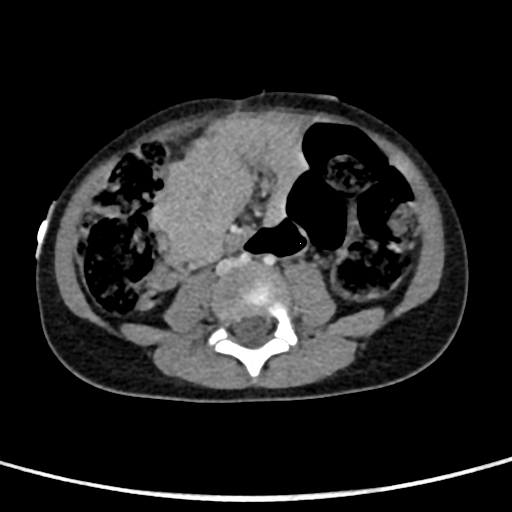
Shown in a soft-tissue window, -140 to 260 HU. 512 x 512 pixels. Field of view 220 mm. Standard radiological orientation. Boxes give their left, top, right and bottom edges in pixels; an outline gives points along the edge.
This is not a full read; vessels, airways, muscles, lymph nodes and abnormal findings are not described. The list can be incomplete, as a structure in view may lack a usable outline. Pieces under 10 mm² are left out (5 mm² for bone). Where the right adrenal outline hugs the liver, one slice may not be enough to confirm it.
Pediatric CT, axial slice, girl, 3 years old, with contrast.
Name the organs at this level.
Large intestine and small intestine.
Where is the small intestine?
Outline (264, 115) (309, 120) (299, 139) (304, 168) (294, 177) (283, 198) (281, 218) (272, 224) (264, 223) (266, 205) (277, 175) (267, 166) (251, 165) (253, 190) (227, 228) (234, 234) (245, 227) (250, 228) (238, 248) (190, 271) (169, 289) (147, 288) (145, 284) (149, 275) (163, 257) (153, 216) (166, 184) (166, 166) (181, 160) (206, 134) (212, 121).
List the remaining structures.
- Large intestine: outline (200, 124) (206, 128) (203, 135) (187, 150) (176, 153) (166, 162) (164, 184) (151, 215) (160, 253) (141, 289) (157, 291) (159, 298) (147, 309) (126, 316) (111, 315) (92, 298) (78, 269) (74, 237) (82, 207) (111, 166) (140, 143); outline (315, 121) (345, 122) (361, 128) (402, 170) (415, 193) (421, 211) (422, 230) (409, 270) (396, 287) (379, 297) (351, 300) (337, 295) (330, 283) (337, 258) (335, 253) (311, 249) (292, 258) (280, 259) (271, 255) (254, 256) (242, 250) (244, 241) (255, 229) (277, 224) (283, 218) (287, 194) (306, 168) (301, 138) (306, 127)
- Bones: outline (275, 304) (279, 304) (285, 309) (291, 328) (296, 337) (296, 342) (293, 345) (289, 344) (287, 350) (269, 356) (260, 367) (257, 375) (251, 375) (246, 365) (239, 358) (231, 354) (217, 351) (215, 348) (216, 345) (210, 343) (210, 338) (213, 334) (218, 330) (223, 329) (226, 333) (225, 338) (227, 340) (250, 350) (261, 348) (276, 337) (275, 333) (278, 328) (279, 320) (270, 311) (270, 308); left=251, top=288, right=267, bottom=303
- Skin surface: outline (268, 90) (307, 90) (336, 96) (400, 132) (433, 166) (459, 216) (469, 267) (465, 308) (448, 346) (430, 365) (402, 381) (367, 391) (295, 401) (170, 401) (113, 393) (83, 381) (63, 365) (48, 344) (37, 299) (36, 255) (62, 200) (63, 187) (99, 148) (129, 126) (163, 108) (196, 98) (239, 97)